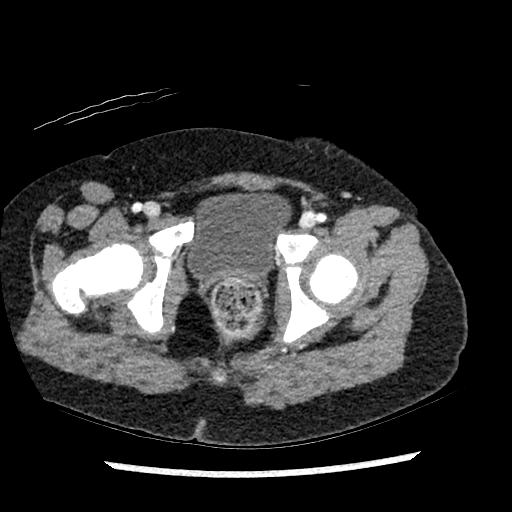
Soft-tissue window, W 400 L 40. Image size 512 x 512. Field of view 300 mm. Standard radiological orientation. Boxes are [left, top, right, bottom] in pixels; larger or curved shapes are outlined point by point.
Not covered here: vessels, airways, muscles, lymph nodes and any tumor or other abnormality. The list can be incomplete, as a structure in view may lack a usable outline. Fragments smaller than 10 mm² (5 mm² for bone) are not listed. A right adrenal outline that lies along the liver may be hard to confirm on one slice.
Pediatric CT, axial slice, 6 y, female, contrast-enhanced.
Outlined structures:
Right proximal femur at outline 118,242 128,244 139,254 142,275 137,286 133,289 85,295 82,298 84,309 79,313 73,314 63,309 52,288 57,274 68,265. The urinary bladder is at outline 233,193 273,193 289,202 289,219 274,239 273,268 266,273 232,268 207,276 196,275 187,264 188,250 195,235 196,213 207,199. Uterus and cervix at outline 238,269 260,274 264,277 264,280 262,283 258,283 245,276 229,275 222,277 208,287 203,287 201,284 201,280 203,278 208,278 224,272. Rectum: outline 228,277 243,277 255,283 263,301 259,324 250,336 239,341 229,339 222,334 210,308 211,295 215,285. Left femoral head at outline 332,254 338,254 344,257 357,272 357,278 353,288 346,296 337,302 329,302 321,299 310,287 310,278 318,262 323,257. Other bones at outline 188,221 193,223 192,238 177,245 169,257 170,265 162,299 161,314 163,323 157,331 149,332 138,323 128,307 128,302 136,292 146,283 152,282 156,277 157,265 154,257 166,257 150,243 149,239 163,229; outline 280,234 307,234 313,236 317,240 317,242 301,261 297,261 293,264 287,263 283,255 277,249 277,239; outline 290,266 301,268 298,278 300,289 310,300 325,310 328,318 322,324 308,330 293,341 286,342 283,337 291,312 291,293 286,268. Skin surface at outline 205,127 322,138 359,157 405,193 455,272 466,303 468,332 465,346 453,376 442,389 414,405 344,433 261,449 230,449 167,440 88,417 53,403 41,393 18,349 1,298 3,211 26,186 60,166 155,134.